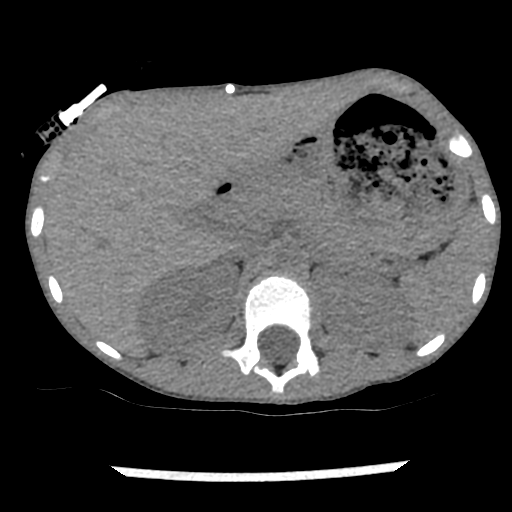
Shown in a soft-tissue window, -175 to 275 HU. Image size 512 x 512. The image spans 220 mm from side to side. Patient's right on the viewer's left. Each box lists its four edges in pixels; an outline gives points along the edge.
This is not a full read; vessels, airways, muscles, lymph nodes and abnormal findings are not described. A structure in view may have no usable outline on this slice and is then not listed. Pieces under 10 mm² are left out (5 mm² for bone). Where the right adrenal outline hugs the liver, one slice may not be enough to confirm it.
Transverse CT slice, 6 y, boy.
Structures:
[{"structure": "liver", "location": ["outline (343, 84) (361, 84) (365, 91) (348, 100) (313, 129) (224, 171) (196, 205) (175, 202) (157, 205) (157, 211) (167, 222) (214, 233) (234, 244) (218, 255) (162, 272) (143, 290) (137, 302) (136, 326) (145, 355) (135, 356) (121, 351) (95, 336) (79, 321) (48, 254) (45, 210) (60, 168) (83, 138) (114, 116) (140, 106) (244, 96) (279, 98)"]},
{"structure": "right kidney", "location": ["outline (214, 260) (231, 262) (237, 268) (236, 303) (229, 326) (214, 337) (185, 349) (168, 353) (151, 350) (142, 338) (138, 323) (144, 293) (165, 274)"]},
{"structure": "gallbladder", "location": ["left=159, top=204, right=188, bottom=223"]},
{"structure": "duodenum", "location": ["left=212, top=179, right=233, bottom=198"]},
{"structure": "pancreas", "location": ["outline (286, 175) (311, 176) (321, 182) (356, 226) (381, 240) (378, 263) (371, 268) (360, 268) (312, 259) (294, 219) (274, 221) (269, 231) (256, 232) (214, 217) (216, 203) (244, 184)"]},
{"structure": "stomach", "location": ["outline (369, 90) (400, 98) (435, 120) (445, 134) (447, 148) (462, 163) (469, 179) (465, 207) (451, 235) (394, 274) (375, 272) (382, 260) (383, 240) (356, 224) (316, 176) (306, 173) (266, 175) (240, 185) (231, 177) (224, 176) (235, 166) (313, 132)"]},
{"structure": "spinal canal", "location": ["left=257, top=325, right=299, bottom=364"]},
{"structure": "left kidney", "location": ["outline (323, 264) (374, 274) (393, 284) (413, 312) (415, 325) (410, 342) (395, 347) (333, 336) (326, 327) (323, 301) (312, 279) (313, 270)"]},
{"structure": "spleen", "location": ["outline (473, 202) (481, 214) (485, 241) (481, 266) (467, 302) (445, 329) (415, 346) (416, 315) (410, 299) (400, 287) (400, 272) (406, 266) (428, 260) (444, 250) (454, 239)"]},
{"structure": "bones", "location": ["left=31, top=208, right=43, bottom=236", "left=39, top=176, right=49, bottom=181", "left=49, top=276, right=62, bottom=302", "left=96, top=341, right=119, bottom=358", "outline (273, 276) (295, 282) (308, 298) (307, 336) (318, 367) (313, 375) (306, 370) (290, 378) (280, 392) (274, 391) (271, 383) (254, 371) (253, 367) (245, 374) (233, 357) (224, 354) (225, 351) (239, 349) (245, 343) (245, 308) (250, 290) (262, 280) with a hole (273, 323) (288, 325) (297, 332) (301, 340) (296, 357) (297, 366) (280, 377) (266, 368) (253, 366) (260, 357) (257, 335)", "left=417, top=334, right=444, bottom=355", "left=449, top=136, right=471, bottom=157", "left=472, top=273, right=485, bottom=302", "left=482, top=195, right=495, bottom=223"]},
{"structure": "skin surface", "location": ["outline (368, 68) (402, 74) (420, 84) (443, 105) (477, 145) (499, 206) (499, 247) (487, 298) (473, 322) (440, 357) (410, 375) (333, 401) (305, 405) (206, 403) (176, 399) (135, 383) (95, 357) (64, 328) (46, 300) (32, 263) (26, 239) (26, 206) (39, 160) (100, 95) (134, 88) (268, 85)"]}]